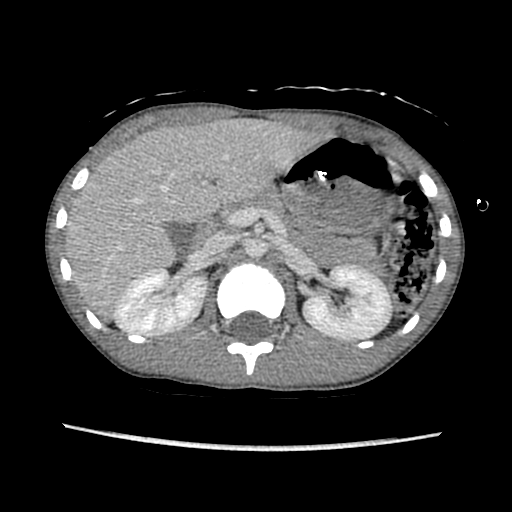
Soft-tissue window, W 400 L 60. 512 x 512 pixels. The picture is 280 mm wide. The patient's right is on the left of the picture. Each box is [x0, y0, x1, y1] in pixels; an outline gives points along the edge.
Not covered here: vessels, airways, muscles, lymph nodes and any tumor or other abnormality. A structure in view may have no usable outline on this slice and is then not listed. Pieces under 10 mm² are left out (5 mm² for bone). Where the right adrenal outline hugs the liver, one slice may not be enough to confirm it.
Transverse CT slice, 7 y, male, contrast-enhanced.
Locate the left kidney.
Outline 344,263 358,265 372,272 389,294 391,318 381,331 371,337 358,340 338,339 315,329 304,316 305,301 328,284 329,274 334,267.
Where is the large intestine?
Outline 399,170 416,180 429,202 435,223 436,248 429,282 421,299 406,318 398,321 394,316 395,300 385,275 385,264 392,220 398,202.
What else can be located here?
- Spinal canal: [233, 313, 268, 343]
- Liver: outline 230,119 268,120 325,136 292,156 271,181 254,194 193,224 168,220 165,232 173,248 174,262 171,265 151,265 133,275 115,297 110,320 105,322 80,292 67,250 70,213 84,184 107,155 134,138 163,128
- Gallbladder: [170, 223, 189, 240]
- Stomach: outline 333,136 351,138 371,146 385,157 391,168 395,182 395,207 389,221 378,231 349,233 315,225 297,217 282,199 279,184 286,166 304,151
- Pancreas: outline 273,184 276,186 277,194 285,208 298,220 337,236 372,238 376,244 382,275 352,261 344,260 330,266 323,266 295,244 286,225 273,210 256,205 239,207 242,202
- Right kidney: outline 155,268 164,268 172,278 189,273 204,274 207,287 201,309 188,324 160,335 139,335 123,331 114,318 120,294 138,275
- Skeleton: [56, 208, 67, 227]; [60, 259, 72, 279]; [72, 168, 88, 189]; [86, 311, 101, 328]; [128, 334, 144, 343]; outline 250,263 264,268 272,274 284,293 284,303 279,315 276,317 270,318 256,310 244,310 227,318 220,311 217,298 222,280 232,268; outline 264,341 270,343 273,347 271,351 261,353 257,356 253,370 250,374 246,372 246,362 244,357 240,353 232,354 227,350 227,347 234,342 240,342 247,346 252,346; [358, 341, 372, 348]; [402, 314, 418, 333]; [420, 173, 437, 196]; [435, 260, 445, 282]; [440, 215, 451, 236]
- Outer skin contour: outline 189,100 245,108 326,108 358,114 393,130 442,177 453,197 463,229 461,274 449,304 433,328 385,372 357,387 305,392 221,390 140,378 112,364 72,321 56,293 45,256 46,219 60,182 80,157 124,116 153,104